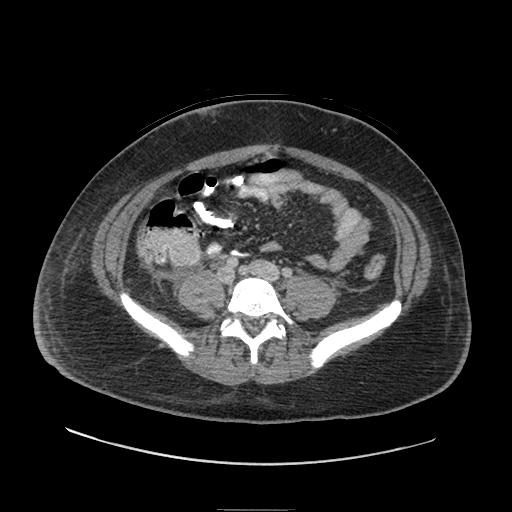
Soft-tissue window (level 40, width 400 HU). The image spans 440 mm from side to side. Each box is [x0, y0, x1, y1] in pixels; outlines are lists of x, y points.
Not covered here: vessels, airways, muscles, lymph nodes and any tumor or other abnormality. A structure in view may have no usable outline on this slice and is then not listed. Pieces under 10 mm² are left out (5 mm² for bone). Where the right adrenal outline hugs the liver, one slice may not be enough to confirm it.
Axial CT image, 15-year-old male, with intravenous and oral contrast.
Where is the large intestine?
Outline 173,195 176,197 177,207 185,210 195,224 201,241 202,260 196,265 181,268 147,265 139,258 136,250 136,231 147,211 156,202; [240, 157, 284, 173]; [363, 253, 386, 281].
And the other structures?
Small intestine: outline 288,168 299,171 311,182 341,192 349,205 369,221 371,230 360,256 330,272 307,261 305,257 311,253 319,253 328,259 337,242 333,238 334,214 331,207 306,193 294,192 286,196 277,209 257,197 235,198 227,189 219,189 205,202 205,206 216,214 234,218 237,228 231,232 202,224 176,194 178,180 189,172 223,178 269,174; outline 212,240 220,245 221,251 224,254 228,253 233,249 238,249 247,252 248,255 246,257 226,256 215,259 209,259 204,255 204,247 208,242; [259, 240, 280, 252]
Skeleton: outline 123,294 125,294 145,312 169,326 184,340 188,342 191,345 192,349 187,353 187,355 178,353 156,333 136,320 124,306 121,298; outline 226,319 229,320 227,324 228,325 235,320 238,320 242,329 252,339 260,334 268,323 272,320 276,321 276,325 278,327 280,325 284,327 285,334 280,338 272,336 264,340 257,348 257,360 255,363 253,363 251,360 250,347 241,338 233,335 222,335 222,323; outline 248,278 265,280 273,288 283,312 291,321 290,323 283,316 272,311 258,316 252,316 240,311 233,312 228,308 235,286 242,280; outline 394,301 399,302 400,311 395,319 388,325 368,336 353,341 336,350 327,357 320,366 316,367 313,365 311,354 324,338 330,334 353,327 368,320 388,307
Outer skin contour: outline 240,98 286,98 356,116 388,135 429,179 451,218 459,240 471,317 471,337 465,362 455,379 441,392 397,411 359,419 267,425 209,421 156,411 105,395 67,378 43,357 36,343 32,321 36,285 54,235 86,184 110,159 155,125 192,108